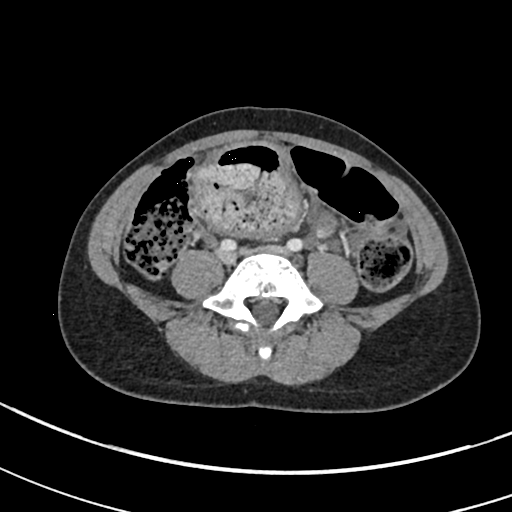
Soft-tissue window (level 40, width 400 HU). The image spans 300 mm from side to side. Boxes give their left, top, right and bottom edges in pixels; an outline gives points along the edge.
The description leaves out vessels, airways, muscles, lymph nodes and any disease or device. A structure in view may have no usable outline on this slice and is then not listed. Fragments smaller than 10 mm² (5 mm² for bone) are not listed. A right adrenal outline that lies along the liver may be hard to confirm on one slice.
Pediatric CT, axial slice, female aged 10, contrast given.
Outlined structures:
Large intestine at outline (247, 140) (312, 146) (373, 172) (401, 206) (394, 230) (409, 242) (413, 250) (413, 260) (405, 277) (385, 292) (366, 288) (356, 270) (357, 227) (306, 193) (297, 228) (279, 241) (259, 243) (235, 239) (198, 224) (187, 247) (169, 272) (158, 281) (147, 279) (122, 258) (124, 230) (134, 202) (143, 187) (162, 168) (186, 154). Skeleton at outline (258, 254) (271, 254) (286, 259) (299, 274) (309, 292) (321, 302) (321, 306) (276, 329) (273, 327) (289, 303) (283, 296) (266, 297) (259, 294) (245, 297) (242, 303) (250, 312) (254, 324) (204, 306) (205, 300) (223, 289) (243, 260); left=236, top=323, right=248, bottom=330; left=259, top=348, right=270, bottom=358. Outer skin contour at outline (240, 106) (304, 110) (340, 122) (383, 149) (438, 203) (465, 252) (477, 292) (481, 320) (475, 352) (452, 381) (417, 401) (394, 409) (357, 414) (317, 414) (148, 401) (104, 385) (77, 363) (60, 331) (58, 288) (66, 252) (83, 211) (123, 166) (157, 140) (199, 116).